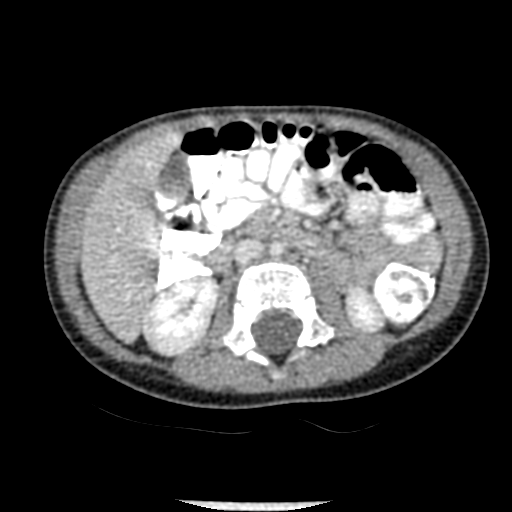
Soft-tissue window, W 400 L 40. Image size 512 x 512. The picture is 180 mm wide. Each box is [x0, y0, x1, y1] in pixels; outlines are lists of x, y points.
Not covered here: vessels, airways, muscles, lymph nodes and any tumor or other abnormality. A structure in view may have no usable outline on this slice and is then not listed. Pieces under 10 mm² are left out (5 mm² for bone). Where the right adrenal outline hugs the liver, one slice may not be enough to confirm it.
CT, axial slice, female, younger than 2 years, IV and oral contrast given.
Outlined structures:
Liver: outline 171,132 181,135 179,142 161,164 147,193 160,233 154,294 141,317 137,335 123,342 100,315 86,285 82,268 84,216 99,183 126,151 150,138. Gallbladder at [158, 157, 190, 198]. The spleen is at [409, 232, 442, 271]. The small bowel is at outline 334,129 361,132 398,153 433,207 437,219 435,229 416,234 402,249 397,249 343,240 338,210 313,216 282,205 262,203 229,228 210,220 212,196 226,159 246,156 261,148 270,152 291,144 304,146 322,132. The large bowel is at outline 242,118 308,124 318,131 306,143 287,142 273,149 258,146 243,155 227,156 221,163 206,212 207,221 224,232 221,241 204,259 213,272 184,277 159,290 159,200 183,198 194,180 192,162 178,147 192,128; outline 390,262 405,264 429,275 435,285 435,291 429,304 408,324 396,324 390,321 374,292 373,283 375,278. The right kidney is at outline 198,276 212,278 218,286 207,331 199,342 185,353 175,356 156,353 147,344 142,330 148,308 153,300 171,285. The left kidney is at [345, 285, 384, 332]. Bone at outline 274,261 288,263 300,270 309,286 308,296 313,298 315,311 322,317 324,324 333,329 333,335 324,343 300,346 297,342 303,322 294,311 289,307 274,306 263,309 250,324 250,333 255,344 251,349 267,360 263,364 248,359 246,352 235,354 224,343 223,337 232,329 234,305 241,302 236,296 244,271. Body surface (skin): outline 292,106 346,108 393,120 434,143 460,171 479,206 489,247 485,290 471,323 460,339 424,371 376,393 339,401 249,409 210,409 165,401 132,389 94,367 62,330 52,309 44,277 46,221 56,190 69,168 99,141 126,126 159,114 202,108.